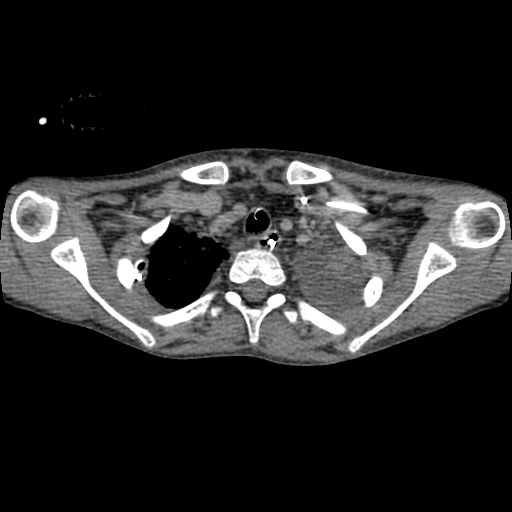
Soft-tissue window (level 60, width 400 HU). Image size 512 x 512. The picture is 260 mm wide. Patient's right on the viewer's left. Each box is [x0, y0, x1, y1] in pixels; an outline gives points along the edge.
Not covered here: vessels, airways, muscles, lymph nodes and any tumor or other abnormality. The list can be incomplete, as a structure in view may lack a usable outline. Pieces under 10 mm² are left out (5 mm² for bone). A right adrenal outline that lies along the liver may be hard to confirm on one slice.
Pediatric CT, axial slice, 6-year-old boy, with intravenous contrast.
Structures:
[{"structure": "right lung", "location": ["outline 176,227 187,233 193,233 198,238 211,239 224,249 227,256 216,267 195,299 181,307 168,307 150,292 146,281 152,248 166,232"]},
{"structure": "spinal canal", "location": ["[242, 279, 266, 302]"]},
{"structure": "esophagus", "location": ["[254, 229, 282, 251]"]},
{"structure": "skeleton", "location": ["[11, 191, 57, 241]", "outline 74,238 77,240 83,255 87,270 87,278 91,288 117,313 133,324 146,330 153,339 153,342 150,345 145,343 129,327 112,315 88,292 72,273 54,260 52,256 53,250 63,242", "[118, 258, 134, 287]", "[142, 218, 168, 242]", "outline 208,295 210,296 210,298 207,302 204,311 185,321 172,325 163,325 155,320 158,316 166,315 184,308", "[182, 162, 227, 183]", "[212, 308, 221, 315]", "outline 229,292 235,293 239,297 240,304 244,308 249,310 264,309 268,304 269,298 276,294 280,294 284,300 279,305 270,309 264,315 259,324 257,338 253,341 250,338 250,331 244,315 226,297", "[230, 250, 283, 285]", "[287, 162, 330, 183]", "[287, 312, 295, 320]", "outline 303,303 316,309 340,324 343,327 343,331 341,333 332,333 305,319 300,312 300,306", "outline 339,224 344,226 361,239 365,246 364,253 359,254 349,246 338,230 337,226", "outline 432,243 442,248 455,260 454,267 450,271 430,282 397,316 371,335 359,347 352,350 350,345 355,339 383,322 412,294 416,285 420,264 429,245", "[364, 277, 381, 305]", "[452, 202, 504, 247]"]},
{"structure": "outer skin contour", "location": ["outline 237,147 319,153 391,170 470,182 491,190 510,210 510,297 496,307 362,357 326,365 286,365 242,356 160,357 95,331 26,311 1,296 1,209 20,181 40,175 94,176 127,172 195,152"]}]